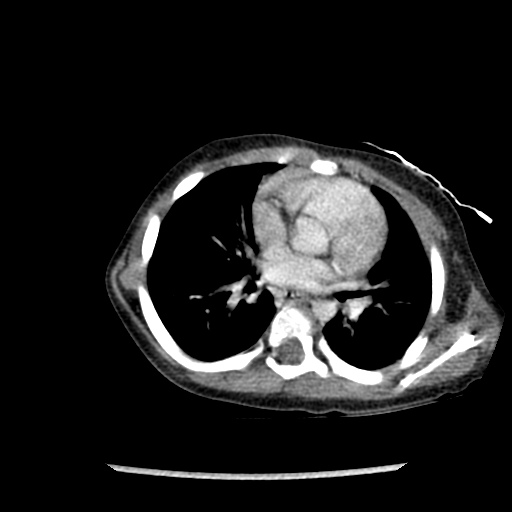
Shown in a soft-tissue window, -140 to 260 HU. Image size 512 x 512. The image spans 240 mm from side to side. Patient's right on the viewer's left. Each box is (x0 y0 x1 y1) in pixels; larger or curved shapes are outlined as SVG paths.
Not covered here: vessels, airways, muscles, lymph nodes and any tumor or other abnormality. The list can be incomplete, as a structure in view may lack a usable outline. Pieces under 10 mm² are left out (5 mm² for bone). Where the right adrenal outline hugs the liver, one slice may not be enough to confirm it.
Axial CT, male aged 2, contrast-enhanced.
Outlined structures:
Right lung: outline M254 164H269L270 167L261 175L255 188L249 205V224L244 204L239 203L234 220L238 232L232 251L214 234L208 235L209 240L225 253L228 262L238 259L246 271L238 279L214 284L206 293H189L186 297L189 300L207 298L213 304L221 294L226 295L223 308L229 320L241 302L248 306L262 304V296L266 293L271 298L273 313L259 336L244 349L212 360L201 359L178 343L158 313L148 286L150 261L160 227L178 199L217 172Z
Heart: outline M311 175L341 177L360 184L374 195L385 215L387 231L378 257L367 270L346 281L326 285L290 282L268 266L258 247L254 222L262 200L277 186Z
Spinal canal: (277 340 302 363)
Esophagus: (283 290 307 301)
Left lung: outline M375 189L388 194L408 218L429 268L431 294L423 321L409 343L382 365L368 368L341 357L330 346L324 329L336 320L348 330L350 342L362 346L364 343L360 339L355 341L354 328L364 311L376 308L385 316H395L385 302L375 300L373 295L378 290L389 288L397 271L402 270L399 267L400 256L385 274L381 273V280L375 282L372 279V269L383 259L390 236V221Z
Bones: outline M140 288L148 295L161 323L172 339L177 352L190 362L196 364H213L233 356L252 352L260 346H262L261 351L241 369L196 371L186 367L168 354L152 333L142 311L139 295Z; outline M152 216H155L159 220L157 236L151 254L148 259L142 264V243L149 224V219Z; (173 172 203 199); outline M285 306L297 310L308 321L309 331L307 333L311 337V352L326 366L327 376L322 377L311 370L287 379L274 371L267 364L266 360L268 357L278 365H300L305 358L302 343L294 335H287L276 346H273L269 341L272 323L277 314Z; (311 159 336 174); outline M321 339L325 341L329 349L338 358L356 368L372 372H378L381 377V380L374 384H360L334 373L329 358L320 348L319 342Z; outline M463 332H466L473 336V339L475 341L480 339L481 341L461 352L452 355L430 371L417 377L407 386L404 387L400 384V382L409 374H414L425 368L434 360L445 353Z; (400 336 426 367); (431 249 444 312)
Skin surface: outline M260 133L287 135L401 160L421 170L447 194L461 218L477 266L501 313L499 332L491 354L470 385L458 393L398 411L373 415H316L261 410L202 397L176 385L150 363L126 330L108 295L106 273L112 255L143 201L176 163L212 141Z